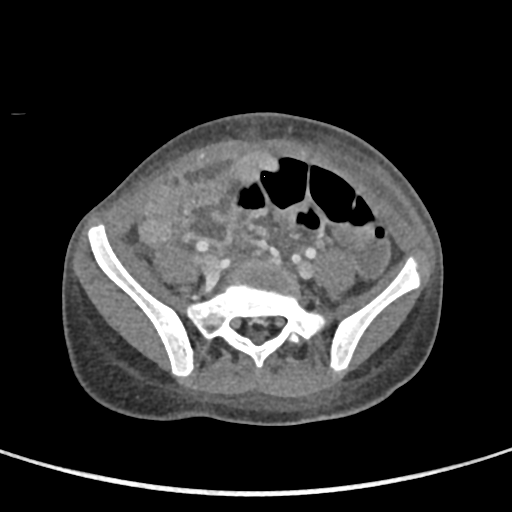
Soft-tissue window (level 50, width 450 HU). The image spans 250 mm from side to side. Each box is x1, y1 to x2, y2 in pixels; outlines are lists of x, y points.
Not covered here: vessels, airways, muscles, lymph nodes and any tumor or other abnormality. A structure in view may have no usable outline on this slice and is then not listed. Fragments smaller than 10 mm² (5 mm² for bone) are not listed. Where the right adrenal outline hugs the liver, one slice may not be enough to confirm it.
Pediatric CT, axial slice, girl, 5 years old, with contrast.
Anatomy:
Small intestine at outline [262, 150, 277, 157, 277, 169, 264, 168, 257, 174, 257, 183, 267, 200, 279, 210, 313, 203, 323, 218, 321, 231, 287, 232, 269, 212, 248, 221, 227, 246, 213, 246, 192, 237, 190, 231, 174, 245, 165, 247, 153, 247, 140, 239, 138, 230, 144, 204, 166, 180, 204, 164]. Large intestine: outline [283, 156, 323, 166, 340, 175, 363, 196, 384, 226, 390, 241, 389, 262, 381, 275, 368, 278, 356, 269, 335, 229, 313, 201, 307, 200, 285, 209, 270, 201, 260, 185, 259, 173, 262, 170, 276, 171, 278, 160]. The skeleton is at outline [99, 225, 103, 226, 108, 243, 125, 270, 151, 296, 172, 309, 180, 320, 192, 350, 193, 367, 187, 375, 177, 375, 172, 371, 168, 353, 151, 320, 98, 264, 88, 232]; outline [239, 285, 294, 298, 304, 311, 320, 316, 323, 323, 308, 338, 296, 333, 297, 341, 293, 341, 290, 332, 264, 358, 259, 367, 249, 354, 234, 347, 222, 336, 207, 338, 188, 315, 191, 306, 207, 302] with a hole [259, 315, 282, 315, 288, 320, 277, 337, 260, 346, 240, 336, 228, 325, 235, 316]; outline [409, 258, 412, 258, 416, 264, 415, 270, 419, 277, 419, 285, 391, 301, 372, 319, 357, 341, 347, 366, 343, 369, 335, 370, 330, 364, 332, 359, 332, 343, 338, 326, 344, 319, 376, 298, 396, 278]. Outer skin contour at outline [249, 112, 292, 114, 342, 128, 382, 153, 410, 183, 433, 221, 441, 246, 441, 311, 431, 350, 420, 369, 384, 400, 358, 413, 335, 419, 260, 426, 207, 418, 151, 421, 112, 411, 83, 389, 66, 349, 62, 326, 62, 275, 72, 234, 94, 206, 167, 141, 204, 122].